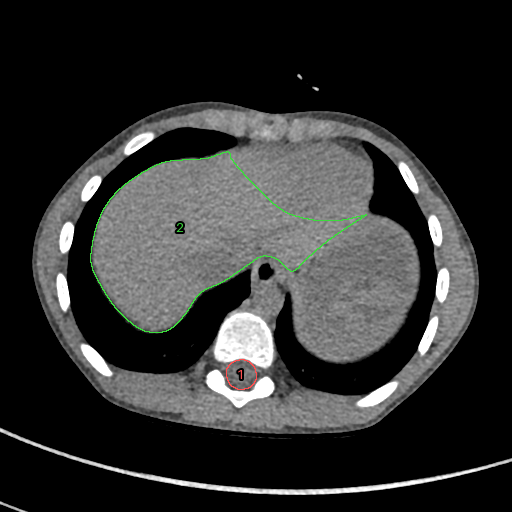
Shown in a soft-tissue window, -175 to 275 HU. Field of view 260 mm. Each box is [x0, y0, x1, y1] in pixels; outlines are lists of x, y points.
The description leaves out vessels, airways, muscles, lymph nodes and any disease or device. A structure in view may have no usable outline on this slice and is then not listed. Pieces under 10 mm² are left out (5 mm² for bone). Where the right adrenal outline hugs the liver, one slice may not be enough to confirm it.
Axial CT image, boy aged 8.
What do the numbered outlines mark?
1: spinal canal
2: liver
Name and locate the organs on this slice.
[{"structure": "right lung", "location": ["outline 177,128 215,130 232,136 236,142 227,149 208,155 154,163 122,184 103,207 93,230 89,256 93,276 116,312 136,330 150,334 173,328 205,292 246,271 249,274 249,294 224,316 211,343 187,368 169,373 134,371 107,361 78,327 70,305 68,254 76,223 105,177 127,157"]},
{"structure": "liver", "location": ["outline 226,151 274,204 290,214 314,220 341,220 366,215 329,239 295,270 290,271 273,257 258,257 229,278 202,291 170,329 144,331 114,307 92,270 90,253 100,214 119,188 148,168 165,161 207,158"]},
{"structure": "spinal canal", "location": ["outline 239,359 249,361 254,366 256,372 256,379 254,383 250,387 244,389 237,389 231,386 226,377 226,368 228,365 231,362"]},
{"structure": "heart", "location": ["outline 325,140 352,144 366,155 371,166 372,189 367,209 362,213 315,217 291,211 263,190 232,154 233,150 245,146 295,145"]},
{"structure": "esophagus", "location": ["outline 263,259 272,260 277,263 281,270 282,276 280,281 273,287 256,288 251,284 251,271 254,265"]},
{"structure": "left lung", "location": ["outline 364,143 373,145 395,165 427,222 437,274 435,292 417,348 397,373 366,393 331,393 302,385 292,376 278,353 274,331 287,297 298,342 320,360 346,364 377,352 395,336 406,320 420,284 420,259 410,233 393,219 371,210 374,167"]},
{"structure": "stomach", "location": ["outline 371,216 381,216 400,225 415,247 418,283 406,312 377,329 344,340 323,340 297,333 292,307 295,276 326,245"]},
{"structure": "spleen", "location": ["outline 401,319 403,319 401,325 386,341 363,357 348,362 333,362 323,359 308,349 299,339 302,336 325,342 343,342 370,334"]},
{"structure": "bones", "location": ["[56, 274, 69, 310]", "[59, 222, 73, 252]", "[81, 176, 100, 200]", "outline 83,344 88,345 97,352 111,372 110,375 102,374 88,361 81,350 81,346", "[124, 133, 153, 154]", "outline 213,370 217,370 222,375 224,379 224,384 231,390 249,392 254,388 257,382 264,377 268,377 272,381 273,390 265,397 251,399 242,406 237,407 223,394 214,391 209,387 206,382 207,375", "outline 244,312 258,316 269,329 273,351 271,362 265,367 245,358 237,358 231,361 219,360 214,353 218,335 224,322 233,314", "outline 390,382 396,382 397,385 395,389 383,400 372,406 360,406 357,404 361,399", "[399, 162, 418, 192]", "[418, 317, 437, 354]", "[428, 215, 442, 245]", "[436, 268, 449, 301]"]},
{"structure": "skin surface", "location": ["outline 196,102 223,102 279,113 335,111 373,122 396,137 418,158 441,187 461,221 477,262 478,291 473,315 457,344 431,375 372,425 341,433 264,438 149,417 105,398 77,367 55,335 40,303 32,268 34,239 46,208 70,176 121,131 153,113"]}]